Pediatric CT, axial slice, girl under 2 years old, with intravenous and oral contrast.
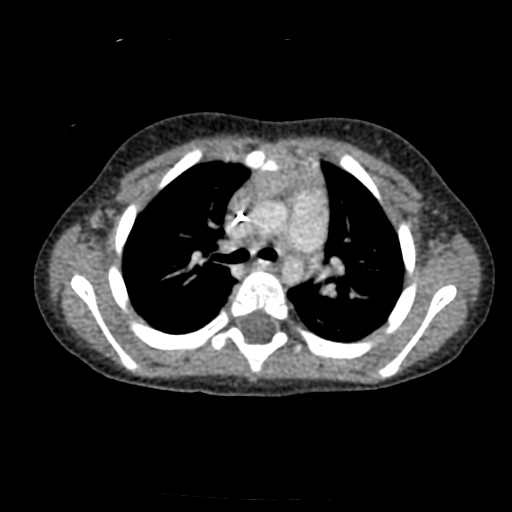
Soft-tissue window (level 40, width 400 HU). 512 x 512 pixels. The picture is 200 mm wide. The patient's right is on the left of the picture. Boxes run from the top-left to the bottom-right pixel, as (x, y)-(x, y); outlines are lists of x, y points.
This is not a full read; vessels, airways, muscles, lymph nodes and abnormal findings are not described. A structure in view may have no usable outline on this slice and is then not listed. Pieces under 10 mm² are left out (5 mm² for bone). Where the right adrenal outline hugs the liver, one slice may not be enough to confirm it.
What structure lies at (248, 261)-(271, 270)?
Esophagus.
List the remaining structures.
Right lung: outline (211, 162) (239, 165) (246, 175) (227, 200) (221, 220) (207, 221) (216, 233) (209, 249) (193, 250) (181, 270) (189, 272) (196, 267) (203, 269) (207, 264) (216, 264) (229, 272) (233, 282) (224, 302) (207, 322) (188, 331) (164, 331) (152, 325) (132, 302) (123, 270) (126, 243) (137, 218) (167, 186) (189, 169)
Thymus: outline (290, 169) (304, 169) (317, 172) (322, 176) (324, 183) (322, 185) (302, 182) (294, 183) (275, 193) (247, 193) (232, 202) (238, 190) (249, 180) (254, 173) (279, 172)
Spinal canal: outline (253, 313) (263, 313) (267, 315) (272, 322) (271, 333) (261, 341) (254, 341) (249, 339) (243, 331) (243, 323) (245, 319)
Left lung: outline (325, 164) (354, 177) (373, 196) (393, 228) (403, 264) (401, 289) (390, 312) (377, 327) (353, 340) (331, 339) (310, 329) (288, 296) (292, 288) (310, 281) (323, 296) (333, 298) (337, 295) (338, 280) (346, 273) (346, 267) (337, 255) (327, 258) (325, 255) (330, 221)
Skeleton: outline (75, 275) (83, 277) (92, 287) (97, 310) (104, 325) (115, 342) (135, 363) (136, 366) (134, 368) (129, 368) (123, 363) (120, 355) (105, 335) (87, 303) (72, 287) (71, 281); (109, 267)-(127, 308); (115, 206)-(135, 251); outline (223, 312) (227, 317) (226, 323) (202, 344) (193, 348) (157, 348) (142, 340) (132, 328) (132, 325) (135, 323) (164, 334) (185, 335) (204, 328); outline (196, 150) (198, 150) (200, 153) (199, 158) (167, 183) (160, 186) (165, 175) (186, 155); outline (232, 328) (236, 328) (241, 333) (243, 341) (249, 345) (269, 344) (278, 332) (283, 333) (286, 337) (286, 340) (271, 352) (263, 360) (260, 365) (260, 368) (257, 371) (255, 371) (251, 368) (248, 359) (240, 350) (237, 344) (229, 336) (225, 338) (224, 343) (218, 349) (212, 345) (212, 339) (215, 336) (223, 334); outline (257, 271) (269, 274) (278, 281) (283, 293) (283, 304) (286, 307) (285, 317) (275, 317) (268, 313) (263, 306) (256, 307) (244, 314) (233, 314) (232, 306) (236, 300) (239, 289) (245, 279); (264, 161)-(276, 169); outline (303, 331) (329, 342) (340, 344) (368, 343) (370, 347) (362, 354) (351, 358) (327, 357) (316, 354) (310, 349) (305, 337) (302, 334); outline (346, 155) (357, 162) (368, 175) (373, 182) (379, 197) (377, 197) (365, 184) (341, 164) (342, 158); outline (448, 285) (452, 285) (456, 289) (453, 298) (432, 317) (417, 341) (404, 356) (395, 372) (383, 376) (380, 373) (380, 370) (393, 361) (408, 344) (422, 325) (434, 295) (441, 288); (387, 285)-(415, 332); (399, 225)-(414, 271)
Outer skin contour: outline (192, 112) (222, 112) (270, 120) (354, 118) (383, 126) (413, 145) (473, 215) (492, 256) (494, 288) (491, 304) (483, 323) (461, 352) (435, 371) (388, 387) (282, 397) (221, 396) (133, 385) (95, 371) (70, 353) (46, 325) (35, 296) (35, 265) (46, 237) (63, 212) (123, 142) (154, 122)